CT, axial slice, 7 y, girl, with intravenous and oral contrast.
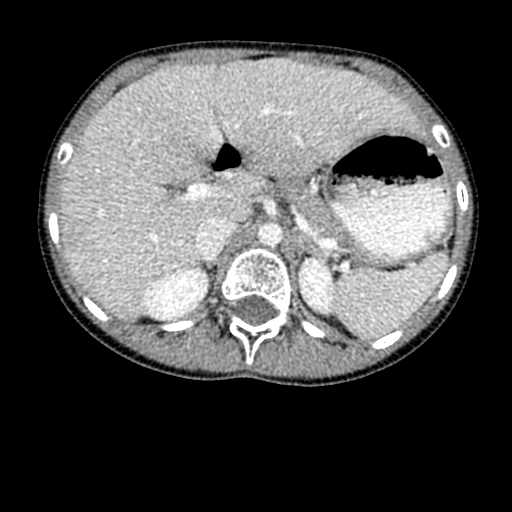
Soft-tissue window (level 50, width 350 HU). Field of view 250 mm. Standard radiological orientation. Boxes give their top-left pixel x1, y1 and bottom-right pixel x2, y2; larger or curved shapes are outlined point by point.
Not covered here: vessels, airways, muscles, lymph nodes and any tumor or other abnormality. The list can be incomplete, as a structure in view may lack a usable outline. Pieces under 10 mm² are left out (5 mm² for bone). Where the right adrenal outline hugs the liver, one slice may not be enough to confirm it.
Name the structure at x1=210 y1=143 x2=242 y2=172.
Duodenum.
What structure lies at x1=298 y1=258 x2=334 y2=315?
Left kidney.
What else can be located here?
- Spinal canal: x1=236 y1=296 x2=273 y2=323
- Liver: outline [264, 58, 344, 68, 370, 78, 405, 102, 419, 117, 431, 138, 380, 129, 354, 141, 332, 158, 285, 177, 237, 226, 212, 260, 175, 267, 155, 277, 143, 293, 139, 314, 134, 321, 114, 314, 88, 297, 77, 285, 70, 268, 60, 211, 64, 178, 87, 122, 131, 83, 151, 72, 181, 65]
- Spleen: outline [435, 252, 441, 252, 447, 257, 447, 267, 422, 307, 406, 321, 379, 337, 364, 339, 341, 320, 337, 312, 336, 287, 343, 275, 356, 270, 396, 272, 425, 261]
- Stomach: outline [383, 132, 402, 134, 426, 143, 443, 166, 453, 201, 454, 218, 444, 237, 425, 256, 404, 263, 379, 263, 375, 259, 356, 234, 338, 218, 324, 181, 324, 174, 340, 157]
- Pancreas: outline [293, 176, 302, 176, 317, 190, 336, 220, 353, 235, 354, 245, 352, 248, 340, 248, 336, 240, 323, 233, 295, 203, 280, 201, 276, 198, 276, 191, 280, 182]
- Right kidney: x1=143 y1=268 x2=207 y2=319
- Skeleton: x1=49 y1=213 x2=58 y2=242; x1=57 y1=143 x2=72 y2=165; x1=84 y1=298 x2=107 y2=320; x1=164 y1=320 x2=191 y2=331; outline [249, 249, 265, 249, 278, 258, 285, 268, 290, 287, 289, 303, 283, 313, 285, 321, 279, 325, 274, 336, 265, 338, 259, 343, 255, 356, 249, 364, 244, 356, 244, 343, 230, 330, 233, 319, 236, 317, 251, 326, 256, 326, 279, 317, 282, 313, 266, 297, 256, 293, 249, 293, 235, 299, 225, 296, 222, 285, 232, 263]; x1=303 y1=322 x2=323 y2=337; x1=373 y1=331 x2=401 y2=348; x1=432 y1=125 x2=449 y2=146; x1=438 y1=266 x2=456 y2=297; x1=456 y1=182 x2=468 y2=210
- Outer skin contour: outline [201, 40, 300, 42, 357, 49, 382, 56, 410, 74, 453, 125, 467, 153, 477, 187, 479, 218, 475, 252, 465, 286, 450, 314, 423, 344, 401, 360, 365, 377, 324, 386, 282, 385, 254, 379, 188, 379, 148, 369, 113, 352, 92, 337, 61, 302, 46, 271, 37, 224, 41, 173, 60, 124, 83, 91, 117, 60, 155, 46]